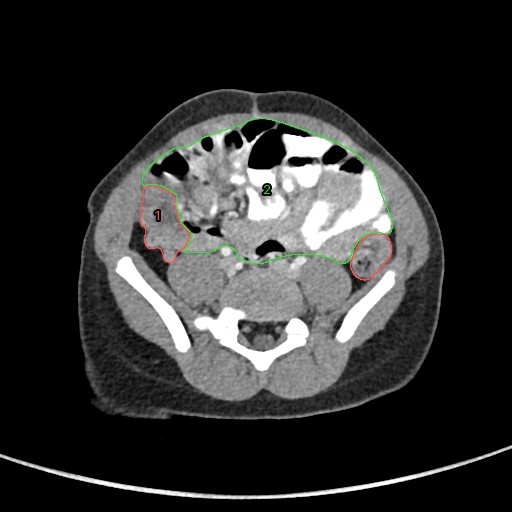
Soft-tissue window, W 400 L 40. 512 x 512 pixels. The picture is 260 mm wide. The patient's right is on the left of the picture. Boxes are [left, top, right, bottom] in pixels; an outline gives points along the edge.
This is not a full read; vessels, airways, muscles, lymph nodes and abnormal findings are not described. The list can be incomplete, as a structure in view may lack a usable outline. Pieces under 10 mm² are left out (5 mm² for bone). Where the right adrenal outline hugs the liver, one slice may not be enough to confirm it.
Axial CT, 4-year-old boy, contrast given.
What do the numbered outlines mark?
1: large bowel
2: small bowel
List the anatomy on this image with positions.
The small bowel is at outline 252,118 272,119 313,132 345,146 365,160 375,172 392,220 391,231 363,235 345,263 313,254 292,254 252,263 240,259 227,245 210,252 184,251 191,234 180,221 176,195 160,185 143,185 145,170 173,148 188,146 204,136. The large bowel is at outline 147,186 157,186 174,196 174,204 179,222 189,234 186,245 176,253 172,262 164,260 159,248 148,248 144,242 145,228 140,223 140,209 143,200 143,189; outline 370,234 386,235 390,241 391,253 389,258 380,269 371,278 364,280 356,277 353,274 350,268 350,262 353,253 361,239. The bone is at outline 123,257 130,258 145,282 175,312 189,341 189,347 185,351 180,351 175,346 172,335 155,308 116,271 117,264; outline 224,308 243,312 244,316 237,321 238,333 236,341 250,350 263,352 271,350 283,343 288,335 285,330 286,326 293,318 303,322 307,328 308,334 305,338 305,343 280,354 266,369 259,370 247,357 223,345 207,327 201,329 194,323 199,317 208,317 216,320; outline 388,271 392,271 394,273 393,285 367,311 351,336 343,342 340,341 336,337 336,335 342,326 348,312 378,283 385,273. Body surface (skin) at outline 218,89 255,92 294,90 328,100 367,130 404,167 426,196 437,219 443,244 440,312 424,363 401,388 349,409 291,419 132,418 104,408 92,396 77,321 78,272 90,196 106,173 162,117 186,100.